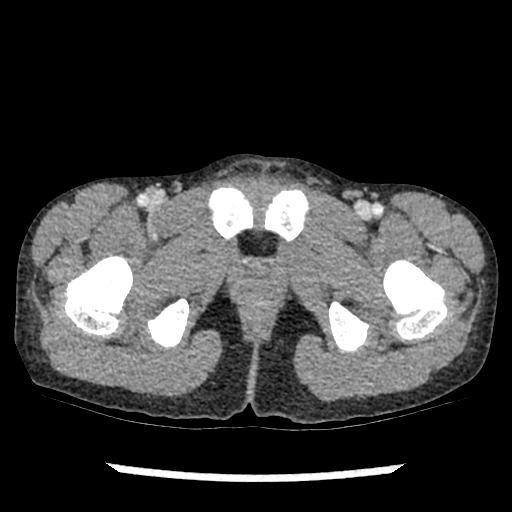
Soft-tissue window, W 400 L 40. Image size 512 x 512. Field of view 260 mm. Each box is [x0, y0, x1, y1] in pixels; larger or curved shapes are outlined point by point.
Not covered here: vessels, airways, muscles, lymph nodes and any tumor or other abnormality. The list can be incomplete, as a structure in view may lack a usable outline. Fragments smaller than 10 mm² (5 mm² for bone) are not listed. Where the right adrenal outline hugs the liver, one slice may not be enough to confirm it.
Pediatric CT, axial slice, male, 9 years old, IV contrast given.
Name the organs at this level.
Rectum, prostate, right proximal femur and left proximal femur.
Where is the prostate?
At [239, 257, 275, 283].
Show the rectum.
At [241, 284, 273, 331].
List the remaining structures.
- Right proximal femur: outline 114,257 123,259 128,265 132,278 131,286 119,311 115,314 117,326 109,333 94,334 81,328 67,314 65,305 68,284 96,264
- Left proximal femur: outline 397,261 412,264 443,290 442,302 446,309 444,317 430,331 412,339 403,337 399,333 397,325 399,321 413,317 419,310 414,309 409,313 398,312 384,289 385,275 389,267
- Other bones: [148, 299, 189, 347]; [209, 187, 253, 238]; [264, 190, 308, 240]; [328, 302, 368, 350]
- Outer skin contour: outline 236,154 295,158 356,181 419,186 442,194 469,210 491,240 498,273 491,340 477,373 456,390 417,407 320,424 299,424 250,413 223,420 156,418 92,405 39,384 29,372 18,348 15,306 20,250 41,209 60,194 95,180 187,172